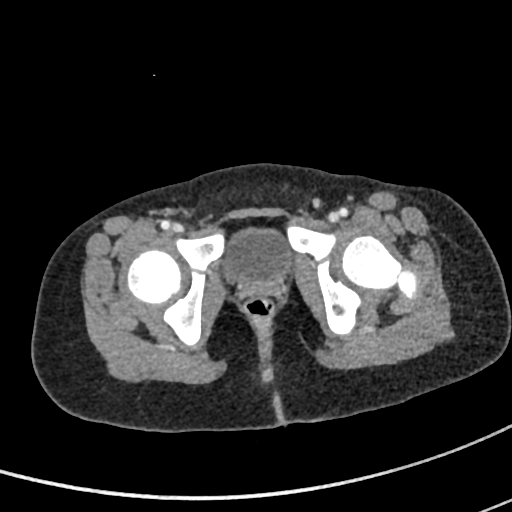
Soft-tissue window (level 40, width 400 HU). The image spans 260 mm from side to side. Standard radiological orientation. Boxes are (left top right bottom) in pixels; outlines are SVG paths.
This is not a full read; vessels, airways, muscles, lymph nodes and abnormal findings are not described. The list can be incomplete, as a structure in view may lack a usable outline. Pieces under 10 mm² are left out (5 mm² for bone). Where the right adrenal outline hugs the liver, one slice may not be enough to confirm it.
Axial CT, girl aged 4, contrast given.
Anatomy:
Urinary bladder: outline M250 228H269L280 233L285 239L290 252L291 265L289 272L281 280L272 284L247 286L225 271V257L230 239L241 230Z
Rectum: (242 297 274 325)
Right femoral head: (128 250 180 304)
Left proximal femur: outline M367 235L381 242L404 268L413 271L417 280L414 298L406 297L396 284L383 289L366 288L353 283L346 277L342 268L344 250L353 239Z
Other bones: outline M192 272L203 274L204 283L200 312V336L195 343L189 345L181 340L174 329L164 319V313L179 299L187 295L192 283Z; (176 234 223 270); (288 226 335 260); outline M325 261L328 262V273L332 280L336 283L340 282L353 291L360 301L355 310L354 324L347 333L340 334L334 332L327 322L323 294L318 279V266Z
Skin surface: outline M254 163L287 164L364 176L428 187L450 196L478 225L510 290V347L482 371L404 403L342 419L276 429L150 433L86 421L63 410L38 380L31 349L40 285L48 262L59 245L86 220L126 198L214 170Z